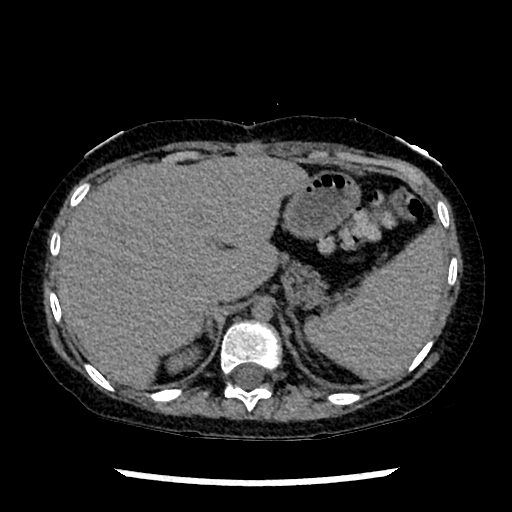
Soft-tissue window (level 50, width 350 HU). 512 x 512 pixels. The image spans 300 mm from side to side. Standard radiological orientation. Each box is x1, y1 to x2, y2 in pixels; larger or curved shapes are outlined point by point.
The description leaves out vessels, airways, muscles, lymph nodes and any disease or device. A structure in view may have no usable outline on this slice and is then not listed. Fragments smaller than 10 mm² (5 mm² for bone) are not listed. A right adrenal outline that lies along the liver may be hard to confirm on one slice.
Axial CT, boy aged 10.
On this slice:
The spinal canal is at x1=234 y1=363 x2=262 y2=389. Liver at outline [228, 156, 286, 160, 301, 167, 308, 175, 295, 190, 280, 199, 275, 226, 268, 240, 277, 250, 278, 265, 248, 295, 209, 307, 195, 336, 159, 359, 152, 380, 144, 384, 121, 382, 92, 359, 62, 307, 58, 263, 68, 221, 89, 194, 120, 173, 143, 166, 194, 164]. The spleen is at outline [432, 225, 437, 228, 441, 241, 441, 290, 429, 330, 413, 355, 394, 373, 379, 379, 366, 379, 321, 352, 304, 334, 305, 321, 350, 304, 368, 275, 390, 261]. Stomach: outline [321, 171, 337, 172, 352, 179, 359, 186, 360, 200, 357, 207, 332, 230, 320, 237, 303, 239, 287, 229, 284, 213, 296, 191]. Pancreas at outline [281, 254, 286, 254, 290, 258, 305, 264, 324, 278, 328, 283, 327, 292, 333, 296, 338, 296, 347, 288, 356, 288, 357, 291, 353, 299, 328, 312, 323, 312, 318, 309, 304, 310, 301, 305, 302, 298, 299, 292, 286, 282, 281, 265]. The large intestine is at outline [397, 183, 402, 184, 423, 203, 424, 213, 419, 219, 400, 218, 393, 227, 382, 229, 379, 241, 367, 242, 361, 249, 337, 248, 326, 256, 318, 252, 316, 242, 334, 233, 358, 208, 363, 206, 370, 190, 375, 188, 386, 194, 389, 188]. The right adrenal gland is at x1=197 y1=317 x2=214 y2=343. Left adrenal gland at outline [285, 310, 289, 310, 293, 314, 299, 325, 302, 336, 312, 344, 318, 353, 303, 338, 301, 339, 306, 351, 304, 351, 301, 348, 295, 335, 293, 321, 286, 314]. Right kidney: outline [195, 343, 198, 343, 203, 351, 198, 362, 194, 366, 183, 369, 173, 375, 168, 374, 164, 366, 164, 362, 166, 359]. The bones are at x1=50 y1=295 x2=61 y2=318; x1=51 y1=238 x2=59 y2=253; x1=71 y1=188 x2=85 y2=204; x1=86 y1=366 x2=110 y2=388; x1=153 y1=390 x2=179 y2=401; x1=221 y1=323 x2=277 y2=371; outline [228, 387, 240, 388, 246, 392, 250, 392, 258, 388, 263, 388, 269, 392, 269, 396, 260, 398, 251, 408, 248, 408, 239, 398, 226, 396, 225, 391]; x1=330 y1=394 x2=357 y2=403; x1=411 y1=344 x2=430 y2=367; x1=438 y1=204 x2=447 y2=223; x1=448 y1=260 x2=456 y2=282. Skin surface at outline [295, 115, 350, 118, 401, 138, 433, 157, 459, 190, 479, 236, 485, 268, 485, 293, 477, 332, 457, 370, 429, 402, 398, 420, 350, 433, 290, 441, 216, 439, 193, 433, 168, 433, 112, 421, 90, 412, 45, 366, 22, 320, 22, 261, 32, 228, 50, 195, 95, 146, 141, 124, 191, 118, 251, 124].